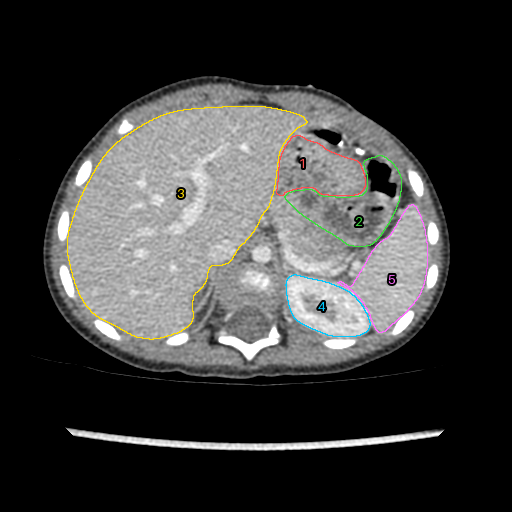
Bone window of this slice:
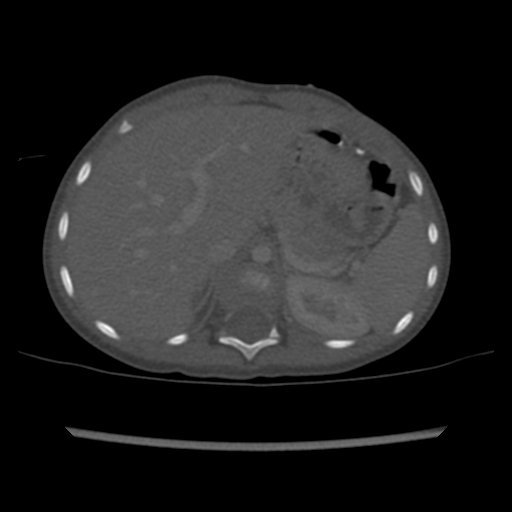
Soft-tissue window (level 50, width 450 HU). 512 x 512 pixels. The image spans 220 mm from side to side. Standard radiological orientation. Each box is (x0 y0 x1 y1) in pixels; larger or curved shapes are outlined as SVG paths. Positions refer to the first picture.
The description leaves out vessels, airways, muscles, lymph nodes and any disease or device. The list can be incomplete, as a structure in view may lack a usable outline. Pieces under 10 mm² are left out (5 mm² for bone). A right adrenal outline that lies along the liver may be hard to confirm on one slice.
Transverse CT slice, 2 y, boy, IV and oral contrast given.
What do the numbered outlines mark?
1: stomach
2: small bowel
3: liver
4: left kidney
5: spleen
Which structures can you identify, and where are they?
| Label | Position |
|---|---|
| Liver | outline M222 106L277 108L299 114L307 122L288 137L279 152L273 194L254 231L228 263L209 268L205 283L193 296L191 323L164 337H136L92 313L78 293L67 255V236L74 211L96 166L122 137L169 112Z |
| Right adrenal | outline M213 267L216 268V271L211 291L204 304L198 310H194L204 297L208 289Z |
| Vertebral canal | (232 308 266 341) |
| Pancreas | outline M277 196L281 197L299 216L340 241L343 244V249L337 255L320 261H308L298 256L288 245L272 210V203Z |
| Stomach | outline M295 135L317 142L332 152L357 160L365 177L363 190L354 195H328L321 194L312 187H302L287 191L283 195L277 194L279 159L285 145Z |
| Small bowel | outline M377 155L386 157L397 168L401 177V191L389 223L370 245L346 244L299 213L284 197L288 192L304 189H312L323 196L361 195L367 187L363 162Z |
| Left kidney | outline M293 274L329 282L349 291L367 313L370 322L368 330L356 336H332L297 321L290 311L285 285L287 278Z |
| Large bowel | outline M313 124H332L339 126L368 143L375 152L369 157L356 158L335 151L321 142L306 136L303 133L306 127Z |
| Spleen | outline M411 204L416 206L421 216L426 235L427 268L424 284L408 310L385 331L378 332L361 300L337 282L341 281L348 286L353 283L371 251L391 233Z |
| Bone | (57 211 69 240); (59 265 74 297); (75 160 91 185); (94 319 120 339); (118 120 132 133); (166 332 188 345); outline M273 327H275L279 335L277 338V342L262 347L250 359H248L236 347L222 343L218 339L221 335L233 336L247 344H252L260 339L266 338Z; (242 272 269 289); (324 338 355 349); (391 310 413 334); (408 170 423 196); (426 264 437 288); (427 222 438 244) |
| Body surface (skin) | outline M204 76L262 84L305 85L325 90L385 128L418 160L434 187L445 217L449 264L443 291L433 312L407 342L379 359L340 373L251 379L211 378L153 372L130 366L94 346L64 318L46 280L44 235L55 195L70 165L98 130L127 104L168 84Z |